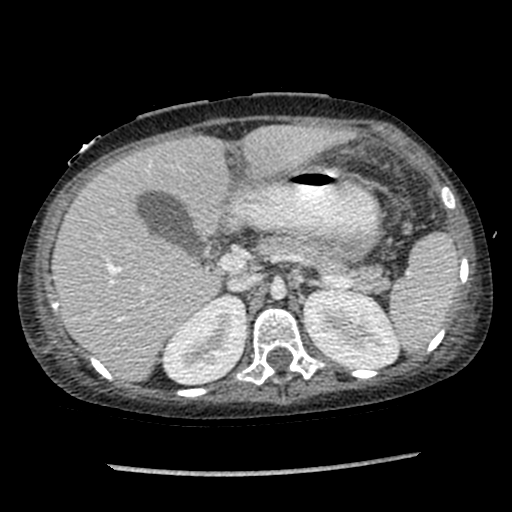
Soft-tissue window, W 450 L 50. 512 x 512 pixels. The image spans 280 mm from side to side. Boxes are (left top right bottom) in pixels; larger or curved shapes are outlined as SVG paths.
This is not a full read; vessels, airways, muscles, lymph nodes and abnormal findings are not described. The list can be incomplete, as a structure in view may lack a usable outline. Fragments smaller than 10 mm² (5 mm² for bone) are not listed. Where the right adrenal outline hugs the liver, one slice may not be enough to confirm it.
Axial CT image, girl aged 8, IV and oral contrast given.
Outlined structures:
- Liver: outline M196 135L214 136L225 144L229 184L215 236L206 239L184 203L164 189L153 187L139 191L134 207L139 220L154 237L218 270L223 285L166 337L155 355L149 375L142 381H129L78 343L66 330L60 317L52 276L56 238L77 194L106 168L156 144Z; outline M270 125L337 128L356 132L357 135L326 147L275 176L255 178L249 174L244 164L242 141L247 133Z
- Gallbladder: outline M147 191H160L174 198L187 212L200 239L217 251L216 256L208 260L199 259L156 235L143 220L137 207L139 195Z
- Right kidney: outline M228 293L243 302L246 312V338L239 359L219 379L191 385L174 381L167 375L162 364L167 343L196 311Z
- Stomach: outline M313 166L330 167L353 176L379 202L382 232L366 255L354 261H344L311 241L289 233L250 227L234 234L223 232L226 205L241 180L268 181Z
- Pancreas: outline M270 235H285L297 238L333 257L350 269L380 265L389 278L390 286L382 292H365L356 289L348 277L315 269L296 256L275 255L261 257L256 253V244L261 237Z
- Spinal canal: (266 347 292 369)
- Left kidney: outline M323 289L355 292L376 302L397 338V358L382 367L358 369L341 365L326 355L310 337L303 318L307 297Z
- Spleen: outline M433 232L448 234L455 245V288L447 312L430 340L421 350L408 353L391 318L390 295L395 282L408 268V256L412 248Z
- Bones: (91 358 111 378); (178 388 205 396); outline M269 309H279L289 313L295 321L301 345L305 352L311 358L324 364L318 367L308 378L306 379L299 371L290 369L293 355L286 346L281 344L274 346L267 352L265 360L273 373L260 384L237 378L236 376L249 367L254 360L256 320L264 311Z; (352 369 376 378); (428 330 444 350); (442 187 454 207); (460 259 468 281)
- Skin surface: outline M261 92H311L374 106L409 126L450 166L473 200L489 253L492 309L489 327L479 350L458 372L415 393L372 405L303 415L216 421L174 419L121 411L73 397L60 388L37 362L24 336L18 312L20 259L42 203L75 155L94 138L159 108Z